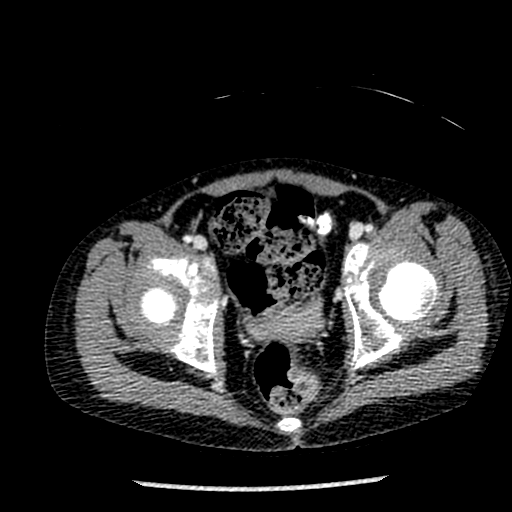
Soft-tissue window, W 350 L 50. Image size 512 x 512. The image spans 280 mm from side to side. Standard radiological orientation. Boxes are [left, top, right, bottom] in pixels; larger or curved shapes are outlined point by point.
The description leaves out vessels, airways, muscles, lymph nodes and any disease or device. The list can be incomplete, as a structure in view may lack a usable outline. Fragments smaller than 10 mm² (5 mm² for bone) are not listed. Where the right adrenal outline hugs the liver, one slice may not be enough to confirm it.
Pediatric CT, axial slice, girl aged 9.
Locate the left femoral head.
Outline 408,262 422,266 429,271 434,279 436,292 433,304 426,314 416,319 403,320 393,316 384,308 380,301 379,293 385,285 390,271 397,265.
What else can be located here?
- Right femoral head: [141, 288, 175, 323]
- Large intestine: outline 278,182 307,189 314,196 317,213 325,211 333,217 333,226 322,239 327,253 324,285 320,295 305,305 274,315 251,316 239,307 226,284 226,268 238,256 223,253 212,240 209,227 212,208 216,199 225,192 263,190
- Uterus and cervix: [247, 301, 322, 340]
- Rectum: outline 273,340 288,343 295,350 299,360 305,366 312,368 321,379 321,387 317,395 304,410 294,415 281,415 272,411 262,399 252,379 251,367 258,350 265,343
- Other bones: outline 186,257 189,264 194,261 198,264 197,270 203,275 206,288 204,295 194,303 205,307 214,301 217,302 212,324 215,366 213,372 181,360 171,350 181,340 179,335 182,332 186,309 192,297 190,290 171,273 164,275 159,269 154,269 152,261 159,258 178,260; [278, 418, 299, 430]; [344, 244, 367, 274]; outline 372,262 372,266 367,271 365,277 368,284 369,305 391,325 394,333 399,335 401,339 396,348 373,361 355,367 356,362 353,359 355,348 354,325 345,295 345,288 361,284 360,276; [374, 277, 385, 290]
- Skin surface: outline 266,157 317,160 406,182 463,208 489,231 510,266 510,298 487,364 464,402 432,419 368,439 280,453 251,453 189,445 96,419 66,403 48,378 44,332 54,285 76,245 110,216 161,188 210,168